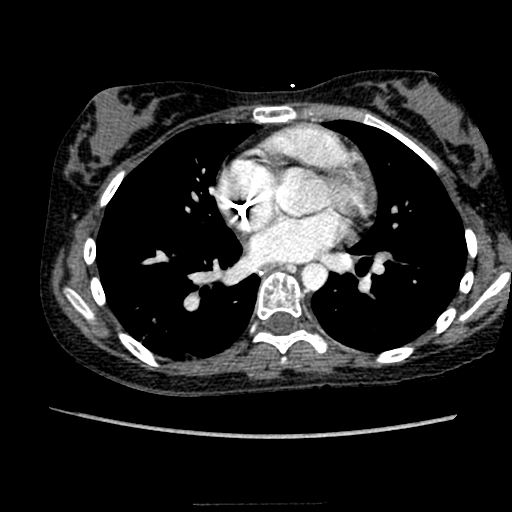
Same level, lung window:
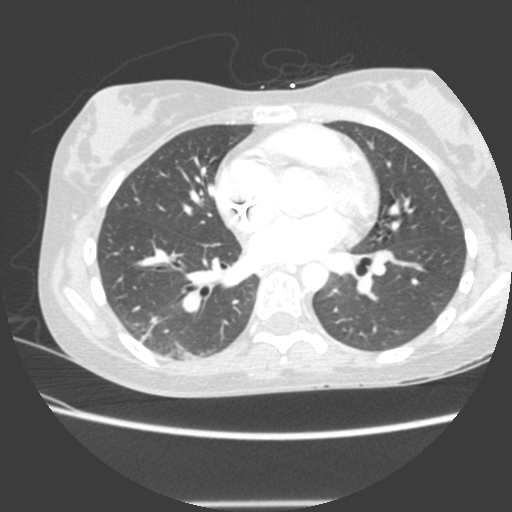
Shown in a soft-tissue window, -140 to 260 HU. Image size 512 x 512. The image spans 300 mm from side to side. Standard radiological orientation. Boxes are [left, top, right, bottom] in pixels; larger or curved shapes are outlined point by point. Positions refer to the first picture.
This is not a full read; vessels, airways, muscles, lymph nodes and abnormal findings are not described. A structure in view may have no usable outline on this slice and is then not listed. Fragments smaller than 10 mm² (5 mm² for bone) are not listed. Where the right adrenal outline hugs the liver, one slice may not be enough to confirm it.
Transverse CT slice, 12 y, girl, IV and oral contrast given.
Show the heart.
Outline 295,122 314,123 332,130 358,148 373,180 376,209 370,225 348,246 305,263 270,263 245,249 218,206 216,183 223,162 248,139 263,130.
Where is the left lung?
Outline 337,120 381,130 416,154 441,183 463,228 465,263 453,296 424,331 401,345 381,351 359,349 335,339 322,326 312,307 314,295 325,286 331,274 350,274 357,281 355,288 376,300 372,278 386,271 387,262 417,270 422,268 417,263 397,259 388,249 372,253 352,252 376,221 380,193 363,151 346,134 328,126 with a hole 406,198 410,200 408,206 412,211 409,213 403,207 with a hole 396,202 400,212 391,214 389,209; [356, 258, 370, 275].
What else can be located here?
Vertebral canal: outline 276,312 285,312 292,317 293,327 291,330 285,333 276,333 269,329 267,323 268,319
Right lung: outline 212,124 253,126 253,130 221,160 213,182 207,186 207,193 215,201 223,223 239,243 241,252 225,268 214,257 208,268 187,273 185,276 194,289 181,300 181,305 187,312 196,312 202,299 200,290 204,287 210,291 218,284 230,288 252,275 259,282 245,327 226,347 210,355 195,355 177,344 175,356 170,352 162,354 144,344 158,322 157,317 153,315 149,328 136,338 108,303 96,259 98,235 109,202 132,171 178,134 with a hole 192,189 198,194 200,190 203,192 199,204 189,196 with a hole 155,247 168,254 173,251 181,255 169,264 140,266 137,262 152,255
Esophagus: [259, 264, 274, 276]
Right breast: outline 158,82 187,82 232,90 237,100 229,106 193,115 171,125 117,164 87,202 77,205 58,199 51,187 58,151 93,97 114,86
Left breast: outline 374,70 425,71 444,81 487,147 502,193 502,202 496,208 480,208 446,161 401,125 364,107 321,100 313,91 318,84 336,76
Bone: outline 69,289 80,296 83,301 87,304 93,314 92,317 87,318 74,306 67,295 69,293; [83, 239, 95, 263]; [90, 278, 104, 304]; outline 121,172 123,173 123,176 119,184 109,200 102,205 100,201 104,192 111,181; outline 122,334 127,335 140,343 151,354 156,364 150,365 133,354 123,344 120,339 120,336; outline 282,106 290,108 295,113 295,116 289,118 286,121 275,122 261,122 254,117 254,111 256,108; outline 300,330 303,330 308,334 317,335 320,338 320,340 324,342 325,350 322,353 320,353 308,341 299,339 293,342 282,353 276,346 269,342 254,341 254,338 261,332 268,333 273,336 285,336; outline 277,272 291,276 296,281 300,293 300,296 297,300 300,308 300,314 295,317 287,311 278,310 273,312 265,319 261,319 258,315 259,293 264,281 272,274; outline 366,114 383,122 405,136 420,148 435,163 437,167 434,168 410,147 391,133 375,125 365,123 364,119; outline 404,347 410,348 411,352 403,359 393,362 378,361 378,359 384,352; [437, 309, 455, 332]; [460, 272, 473, 292]; outline 506,272 508,273 508,279 503,287 497,293 485,299 470,315 465,319 461,320 460,317 476,303 503,273; [465, 230, 477, 256]
Body surface (skin): outline 377,68 422,70 441,77 473,121 495,167 510,211 510,302 505,308 497,338 485,355 437,377 392,385 322,386 241,395 179,397 141,391 117,383 81,365 62,348 52,334 42,309 38,282 40,256 54,159 64,135 92,98 115,86 166,80 198,82 249,93 290,91 350,72